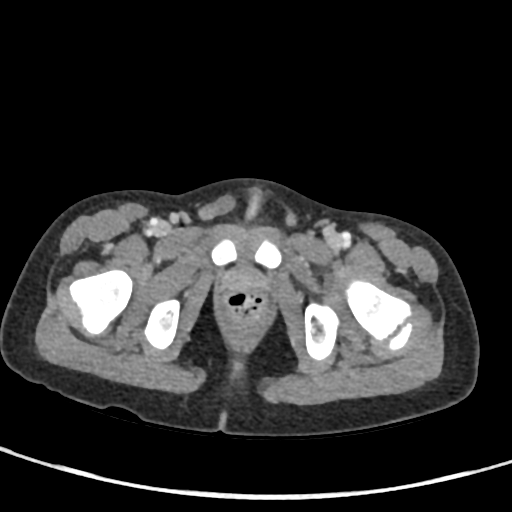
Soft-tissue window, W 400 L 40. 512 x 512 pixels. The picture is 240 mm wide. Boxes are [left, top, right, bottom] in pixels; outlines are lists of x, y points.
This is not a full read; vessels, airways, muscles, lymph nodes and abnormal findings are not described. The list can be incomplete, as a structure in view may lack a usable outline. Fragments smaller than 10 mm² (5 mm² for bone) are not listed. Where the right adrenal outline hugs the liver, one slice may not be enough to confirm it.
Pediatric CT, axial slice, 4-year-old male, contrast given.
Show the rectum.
Outline 236,289 257,290 265,293 268,297 268,309 265,317 250,334 244,337 235,335 228,328 221,309 221,300 223,296.
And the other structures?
- Right proximal femur: outline 111,271 122,271 130,278 131,292 129,299 126,305 110,319 103,330 91,332 87,330 83,323 82,312 72,297 70,285 78,280
- Prostate: outline 237,266 251,267 258,270 266,277 266,282 263,285 255,287 232,287 226,285 222,280 223,275 230,269
- Left proximal femur: outline 356,281 370,284 405,302 409,306 410,314 389,335 382,339 378,339 369,333 359,323 350,308 346,297 346,288 349,284; [389, 323, 411, 349]
- Other bones: outline 169,300 176,300 179,303 178,319 173,339 166,347 161,349 155,347 150,343 146,337 145,329 152,310 159,303; outline 224,240 229,240 233,244 236,252 236,257 235,259 219,265 215,263 212,259 212,251 217,245; outline 264,241 267,241 272,244 280,254 280,262 275,267 268,267 257,261 255,258 256,252; outline 311,304 327,306 334,312 338,321 333,347 329,354 322,359 313,358 308,353 306,347 305,311 306,308
- Skin surface: outline 235,178 268,180 330,206 390,216 419,228 438,242 461,278 477,328 479,361 475,382 468,394 442,413 376,431 316,439 241,439 161,429 121,411 82,407 28,381 1,363 1,308 33,248 66,209 85,198 110,191 137,189 174,193